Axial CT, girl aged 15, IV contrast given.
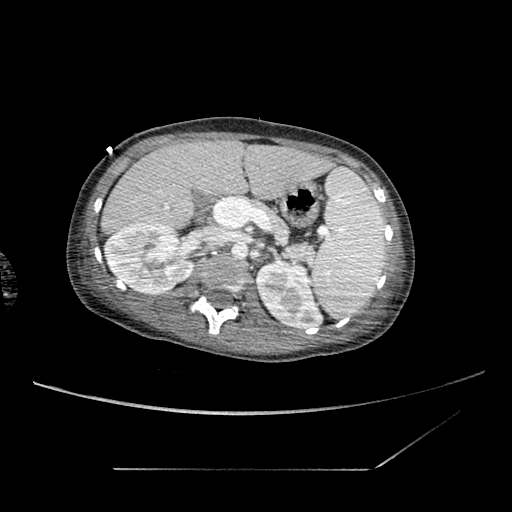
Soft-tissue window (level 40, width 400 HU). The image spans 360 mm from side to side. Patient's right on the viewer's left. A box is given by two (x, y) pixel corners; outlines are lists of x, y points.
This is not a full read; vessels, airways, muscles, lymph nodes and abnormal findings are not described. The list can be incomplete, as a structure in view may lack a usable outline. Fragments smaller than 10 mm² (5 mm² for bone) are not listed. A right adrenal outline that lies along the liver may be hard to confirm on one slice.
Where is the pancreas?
Outline (247, 198) (255, 198) (261, 201) (284, 221) (289, 230) (289, 238) (286, 244) (288, 246) (293, 244) (306, 243) (314, 249) (315, 254) (310, 268) (303, 259) (285, 258) (281, 255) (285, 246) (276, 244) (276, 240) (270, 230) (271, 225) (266, 213) (262, 209) (254, 207).
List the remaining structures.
Liver: outline (208, 140) (236, 141) (245, 146) (278, 146) (334, 165) (273, 199) (260, 199) (249, 190) (223, 195) (207, 195) (193, 190) (193, 216) (182, 228) (160, 221) (136, 221) (111, 234) (101, 230) (106, 202) (132, 165) (167, 146)
Right kidney: outline (140, 223) (160, 223) (173, 228) (178, 235) (179, 244) (166, 259) (169, 262) (187, 259) (193, 263) (188, 277) (167, 291) (146, 293) (132, 289) (112, 272) (106, 261) (103, 249) (105, 242) (119, 230)
Duodenum: outline (203, 198) (210, 199) (210, 204) (206, 211) (204, 220) (198, 224) (195, 222) (195, 220) (200, 202)
Spinal canal: (209, 291)-(232, 307)
Left kidney: outline (277, 262) (297, 264) (304, 269) (314, 302) (322, 317) (319, 324) (304, 328) (291, 326) (278, 320) (265, 306) (258, 292) (256, 277) (262, 267)
Stomach: (279, 182)-(319, 227)
Spleen: outline (339, 165) (355, 172) (373, 194) (381, 214) (385, 244) (381, 273) (373, 291) (359, 309) (342, 319) (330, 316) (323, 309) (311, 284) (316, 254) (329, 234) (324, 220) (327, 201) (325, 180) (329, 172)
Bones: (94, 199)-(101, 211); (95, 248)-(101, 260); (117, 280)-(125, 289); outline (202, 296) (217, 313) (228, 308) (232, 308) (234, 306) (237, 308) (235, 317) (228, 318) (223, 321) (219, 326) (218, 332) (215, 334) (210, 333) (209, 331) (210, 324) (207, 317) (198, 309) (192, 310) (192, 306); (306, 327)-(317, 334); (336, 318)-(348, 327); (374, 189)-(384, 201); (377, 276)-(385, 288); (384, 225)-(392, 240)
Skin surface: (1, 255)-(15, 299); outline (216, 116) (255, 118) (334, 136) (364, 151) (387, 175) (409, 219) (415, 265) (403, 306) (392, 324) (377, 338) (361, 347) (330, 355) (281, 363) (252, 361) (145, 337) (98, 315) (80, 300) (68, 274) (66, 246) (76, 200) (91, 171) (114, 146) (138, 132)